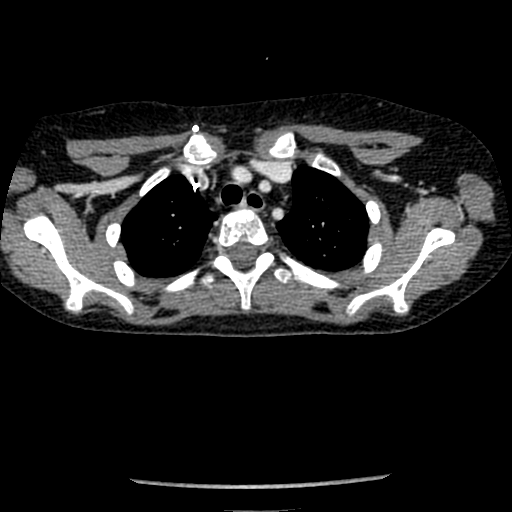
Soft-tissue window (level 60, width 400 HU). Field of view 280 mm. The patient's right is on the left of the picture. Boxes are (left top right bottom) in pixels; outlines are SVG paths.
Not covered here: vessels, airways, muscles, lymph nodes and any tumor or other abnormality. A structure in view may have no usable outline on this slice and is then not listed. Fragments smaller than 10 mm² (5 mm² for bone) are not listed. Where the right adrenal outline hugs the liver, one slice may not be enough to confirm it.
Axial CT, girl aged 9.
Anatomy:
Spinal canal: outline M240 242L248 243L255 249V259L251 264L247 266L236 265L230 258V251L232 247Z
Right lung: outline M174 176H182L187 181L213 218L197 258L186 269L172 275H143L128 256L122 226L127 216L153 188Z; about 19.0 cm² on this slice
Left lung: outline M299 168H312L328 174L363 207L367 220L365 245L359 258L351 265H323L320 261H313L305 252L299 257L282 238L277 226L294 205L292 177Z with a hole M322 220L326 222L327 230L316 232L309 225L314 223L317 228Z; about 18.1 cm² on this slice
Esophagus: outline M251 191H256L262 196L264 206L261 210H254L243 207L241 205L246 195Z; about 1.1 cm² on this slice
Skeleton: outline M38 216L46 217L58 231L68 263L80 274L93 282L125 296L132 306L130 313L114 297L103 291L94 289L87 291L82 296L81 307L79 309L76 310L67 307L66 303L71 289L69 280L58 267L50 251L41 243L31 240L24 231L25 223Z; (106 223 120 246); outline M116 261H122L131 270L133 274V284L131 286L124 284L118 278L114 269V262Z; (140 168 168 195); (167 271 195 291); outline M193 135H201L210 148L215 152V156L207 163H191L184 155V147Z; outline M266 252L270 253L273 256V259L271 263L259 275L254 283L249 295V306L247 308H244L242 306V297L240 295L239 289L228 275L222 272L214 265V261L218 256L223 255L229 260L234 270L242 274H247L255 268L256 260L258 257Z; outline M242 209L251 210L253 212L260 221L267 239L263 243L257 245L253 244L248 240V235L244 231L232 244H221L218 239L220 236L224 217L230 213Z; outline M288 133L292 134L295 145L292 155L287 157H276L272 155L270 153V149L275 145L278 138Z; outline M286 258H289L312 271L326 277L335 282L337 285L331 288H324L314 286L300 279H290L286 282L281 281L275 275V271L279 269L289 270L291 268L285 261Z; (312 154 339 175); outline M435 228L449 230L454 234V240L450 244L441 245L432 250L416 272L408 280L403 294V299L407 306L406 310L396 311L393 299L387 294H380L365 300L355 312L351 314L347 311L348 305L355 297L379 290L399 279L416 261L426 236Z; outline M375 243H378L381 246V254L379 261L370 272H366L364 267V257L368 249Z; (366 201 380 223)
Outer skin contour: outline M323 93H355L382 98L449 118L471 131L491 157L510 213V262L478 291L436 318L404 331L371 335L218 337L92 331L55 321L1 286V211L22 152L35 127L44 118L125 101L197 106Z